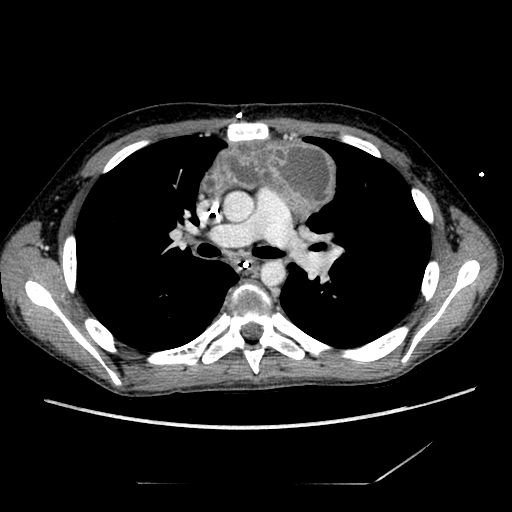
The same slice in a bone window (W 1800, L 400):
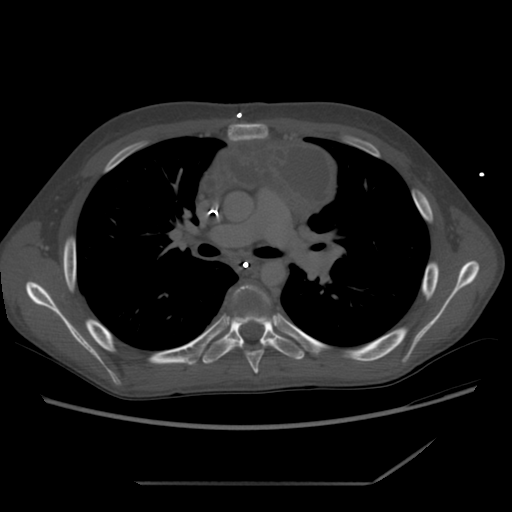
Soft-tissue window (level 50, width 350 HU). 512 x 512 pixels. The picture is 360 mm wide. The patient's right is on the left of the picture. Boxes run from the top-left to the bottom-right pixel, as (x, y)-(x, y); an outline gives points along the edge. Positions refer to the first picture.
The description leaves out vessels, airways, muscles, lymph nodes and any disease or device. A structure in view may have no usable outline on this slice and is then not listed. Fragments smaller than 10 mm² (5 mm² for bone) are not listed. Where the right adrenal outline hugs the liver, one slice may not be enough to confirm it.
Axial CT image, 14 y, male, with intravenous and oral contrast.
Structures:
The spinal canal is at outline (247, 323) (255, 323) (261, 326) (262, 332) (259, 337) (252, 339) (247, 338) (242, 334) (242, 326). Right lung at outline (182, 136) (216, 138) (224, 145) (215, 152) (199, 179) (194, 200) (197, 220) (193, 222) (192, 212) (184, 207) (181, 219) (177, 217) (172, 222) (173, 228) (166, 233) (170, 241) (159, 255) (173, 248) (182, 252) (188, 250) (196, 258) (226, 264) (237, 275) (237, 280) (227, 289) (219, 309) (198, 335) (167, 349) (140, 349) (119, 339) (94, 314) (80, 292) (76, 228) (90, 191) (105, 174) (139, 150) with a hole (180, 167) (183, 170) (176, 193) (171, 185); outline (201, 244) (208, 244) (216, 248) (218, 250) (218, 253) (216, 255) (209, 256) (201, 255) (198, 252) (198, 247). Left lung: outline (318, 138) (352, 146) (392, 167) (407, 185) (429, 233) (429, 256) (410, 307) (384, 333) (349, 347) (331, 345) (313, 337) (290, 318) (280, 302) (282, 289) (290, 275) (290, 265) (300, 268) (311, 282) (317, 280) (323, 286) (332, 282) (330, 269) (346, 252) (335, 241) (343, 237) (335, 229) (317, 233) (308, 224) (313, 214) (336, 197) (338, 187) (338, 164) (328, 151) (314, 142). The thymus is at outline (272, 140) (302, 141) (323, 150) (331, 158) (335, 168) (335, 186) (326, 203) (312, 213) (300, 214) (273, 185) (266, 182) (250, 187) (233, 186) (216, 193) (201, 191) (203, 177) (223, 149) (238, 143). Esophagus: outline (238, 254) (247, 254) (254, 257) (257, 260) (258, 272) (255, 276) (245, 277) (240, 275) (234, 269) (232, 265) (232, 259). Bones: outline (28, 281) (33, 281) (39, 284) (49, 293) (59, 310) (97, 352) (105, 366) (115, 374) (120, 382) (119, 383) (115, 383) (105, 367) (73, 337) (58, 315) (49, 308) (34, 303) (29, 298) (25, 290) (25, 284); outline (71, 237) (73, 238) (75, 243) (75, 282) (72, 291) (68, 288) (63, 273) (63, 249) (66, 241); outline (88, 319) (97, 321) (111, 334) (113, 347) (115, 350) (114, 351) (109, 351) (103, 348) (93, 339) (85, 326) (85, 322); outline (138, 142) (146, 143) (125, 156) (113, 167) (107, 171) (104, 171) (104, 168) (107, 163) (119, 151) (127, 146); outline (235, 312) (238, 316) (249, 312) (270, 318) (279, 313) (305, 334) (327, 347) (314, 355) (305, 350) (295, 339) (295, 343) (304, 354) (298, 360) (266, 345) (256, 373) (249, 364) (245, 351) (262, 348) (260, 338) (264, 330) (260, 323) (250, 320) (242, 324) (239, 329) (244, 341) (243, 347) (236, 346) (213, 362) (204, 363) (202, 357) (213, 342) (229, 331) (228, 325) (206, 344) (194, 364) (153, 364) (149, 360) (155, 353) (189, 343) (224, 314) (231, 319) with a hole (274, 326) (293, 339) (277, 334) (273, 330); outline (238, 123) (264, 124) (267, 129) (267, 135) (263, 138) (233, 141) (228, 136) (228, 130) (230, 125); outline (246, 284) (254, 286) (264, 293) (268, 298) (269, 302) (264, 300) (260, 293) (247, 288) (240, 291) (235, 297) (235, 291) (242, 285); outline (345, 136) (350, 136) (370, 143) (377, 149) (379, 152) (379, 156) (376, 156) (360, 147) (345, 141); outline (403, 327) (406, 328) (407, 331) (402, 341) (390, 352) (380, 358) (367, 362) (361, 362) (344, 356) (346, 351) (359, 349) (378, 338); outline (470, 260) (475, 260) (479, 264) (479, 270) (475, 279) (471, 283) (457, 291) (449, 301) (437, 321) (416, 343) (409, 357) (404, 362) (402, 361) (402, 359) (408, 352) (416, 334) (439, 311) (452, 291) (456, 283) (460, 268) (467, 261); outline (413, 190) (418, 190) (421, 192) (429, 202) (433, 215) (431, 221) (425, 219) (418, 209) (412, 195); outline (431, 262) (435, 262) (437, 264) (439, 274) (438, 281) (433, 294) (429, 299) (426, 299) (422, 291) (422, 283) (426, 268). Skin surface at outline (174, 102) (329, 102) (373, 112) (399, 127) (446, 174) (489, 227) (501, 249) (501, 276) (475, 321) (452, 345) (404, 375) (383, 383) (351, 387) (306, 385) (257, 393) (176, 394) (155, 399) (127, 399) (97, 387) (40, 349) (13, 325) (8, 316) (1, 296) (1, 238) (67, 158) (95, 130) (127, 112).